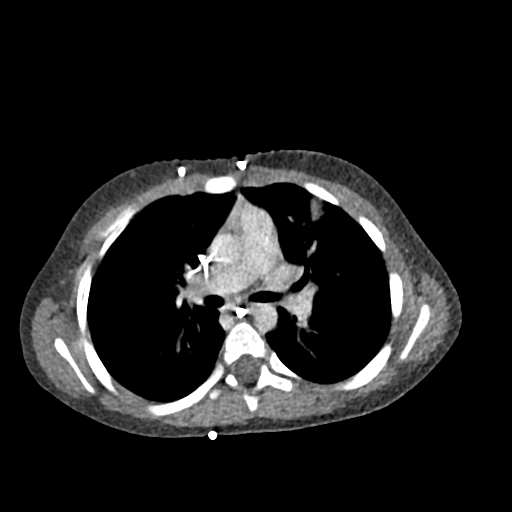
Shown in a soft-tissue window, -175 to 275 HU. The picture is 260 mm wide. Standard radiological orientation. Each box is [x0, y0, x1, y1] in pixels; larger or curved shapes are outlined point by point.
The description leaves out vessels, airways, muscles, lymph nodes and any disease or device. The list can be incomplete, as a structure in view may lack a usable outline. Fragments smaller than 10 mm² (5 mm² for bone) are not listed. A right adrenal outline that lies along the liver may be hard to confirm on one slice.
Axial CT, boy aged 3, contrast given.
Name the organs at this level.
Right lung, thymus, esophagus, spinal canal and left lung.
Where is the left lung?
Outline 272,184 294,184 303,189 309,196 309,218 312,222 322,218 326,204 341,209 361,227 383,261 389,288 387,334 375,354 359,370 343,379 329,383 307,379 286,365 268,342 267,334 277,329 283,311 294,323 295,338 300,344 301,331 308,334 314,331 310,323 314,297 319,290 310,278 304,280 307,274 312,273 312,266 284,255 272,216 265,207 250,198 252,188 with a hole 315,239 316,251 307,258 305,250.
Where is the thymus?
Outline 238,193 240,193 246,200 242,203 239,216 239,225 241,233 237,233 225,225 228,216 236,202.
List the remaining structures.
- Right lung: outline 196,192 231,193 234,199 210,243 197,255 196,266 185,267 184,284 178,289 175,303 180,306 185,302 191,307 202,304 208,296 219,296 223,302 217,308 217,320 224,332 223,342 209,375 195,389 171,401 150,400 118,382 98,355 88,325 90,287 108,249 143,209 167,196 186,196
- Esophagus: outline 232,300 242,300 247,302 251,306 251,318 248,321 237,321 233,316 226,311 226,304
- Spinal canal: outline 244,354 251,354 255,356 258,359 260,366 260,373 257,381 253,385 249,386 244,385 238,381 233,373 233,366 235,362
- Bones: outline 57,338 62,340 65,344 72,359 85,380 93,389 93,391 89,391 84,386 70,363 56,349 54,344; outline 88,267 90,283 87,295 85,325 82,331 77,315 77,290 80,280; outline 84,340 93,348 103,365 109,376 113,390 106,387 98,379 90,367 84,350; outline 128,209 133,210 132,214 127,220 124,227 101,255 100,251 104,242 111,232 110,231 106,235 103,235 103,233 124,211; outline 220,366 222,369 220,376 204,395 196,402 178,411 162,415 157,415 150,410 150,407 152,406 168,404 188,396 205,383; [206, 177, 235, 192]; [210, 390, 218, 398]; outline 243,322 248,324 262,340 265,350 264,354 262,356 254,356 250,353 242,353 236,359 228,363 224,358 226,352 226,340 231,330 236,325; [226, 374, 237, 386]; [244, 395, 257, 410]; outline 264,365 271,374 288,380 292,386 291,389 286,391 269,384 259,388 257,384 261,373 261,368; [270, 353, 296, 376]; [305, 183, 337, 203]; outline 386,346 389,346 390,352 385,364 378,373 363,385 350,389 344,388 344,386 350,382; [359, 217, 385, 250]; outline 391,274 396,274 402,283 402,305 400,312 397,316 395,316 392,311 390,291; outline 424,305 426,305 429,310 428,320 413,342 406,356 402,358 400,356 408,343 410,336 418,321 418,318 420,316 422,306
- Skin surface: outline 274,150 308,150 345,160 375,179 399,206 446,272 459,300 459,331 434,368 401,397 364,415 301,429 216,437 153,437 130,433 83,415 43,388 31,374 23,356 21,310 32,282 83,202 116,175 150,162 227,158